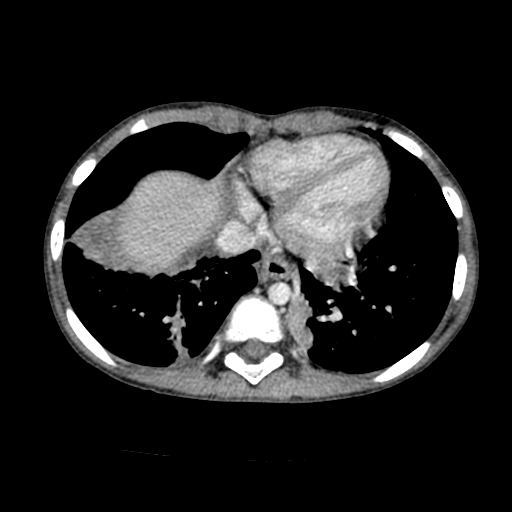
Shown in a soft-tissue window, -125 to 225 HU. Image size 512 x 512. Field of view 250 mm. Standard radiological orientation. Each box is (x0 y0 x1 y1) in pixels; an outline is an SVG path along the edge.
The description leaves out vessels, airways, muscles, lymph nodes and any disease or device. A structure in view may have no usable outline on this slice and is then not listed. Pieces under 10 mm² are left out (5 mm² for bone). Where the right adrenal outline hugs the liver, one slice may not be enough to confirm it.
Axial CT, girl aged 8, with intravenous contrast.
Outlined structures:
| Organ or tissue | Where |
|---|---|
| Spinal canal | (241 339 265 356) |
| Right lung | outline M68 244L105 272L134 274L149 282L161 274L177 284H191L200 293L202 284L210 278L209 273L222 260L235 259L253 250L258 254L250 264L255 272V284L234 301L204 347L194 355L182 341V332L188 322L182 311V295L178 293L172 313L161 318L168 327L169 334L165 340L174 350V356L166 365L138 363L103 345L74 309L62 267L64 249Z; outline M178 122L203 126L224 136L245 134L247 140L214 175H201L180 167H156L143 173L119 202L88 217L67 233L66 221L74 196L96 167L127 138Z; about 47.1 cm² on this slice |
| Left lung | outline M375 133L407 151L429 171L455 220L457 252L451 292L433 330L396 361L370 371L349 372L325 367L309 354L315 336L309 320L335 324L344 319V314L335 297L321 302L327 306L323 312L312 305L302 290V273L305 271L312 276L318 290L324 286L338 296L351 288V296L356 295L361 300L366 298L359 287V277L368 268V258L362 256V250L386 225L397 199V189L392 181V162Z with a hole M386 303L393 308L394 320L383 309Z; about 42.9 cm² on this slice |
| Heart | outline M323 132L358 134L377 144L389 165L388 197L368 237L349 255L336 259L286 255L267 246L239 214L230 193V175L243 156L265 140Z; about 39.0 cm² on this slice |
| Esophagus | outline M272 256L279 257L294 267L292 273L286 279L264 280L260 277L259 266L261 262Z; about 1.7 cm² on this slice |
| Liver | outline M158 171L181 172L202 181L219 196L224 212L212 233L176 265L161 272H141L129 266L121 255L113 223L139 181Z; about 19.4 cm² on this slice |
| Skeleton | (51 221 63 258); outline M69 310L76 316L85 329L101 346L112 361V363H108L97 356L76 335L67 318V312Z; (73 160 95 184); (132 120 146 132); outline M230 353H234L247 365H257L273 353H278L282 357V362L277 367L267 373L257 383L253 384L241 374L226 365V356Z; outline M252 298L270 305L274 309L277 317V328L281 336L277 340L264 341L255 336L248 337L243 340L228 338L227 332L232 327V319L236 308L243 301Z; outline M425 343L428 345L427 349L424 354L411 367L390 379L383 381H379L376 379L378 376L385 372L394 364Z; (390 132 421 155); (443 187 462 216); outline M460 256H462L466 262V276L461 294L459 297L456 298L453 293V284L456 263Z |
| Outer skin contour | outline M194 101L219 102L264 113L308 106L364 110L401 124L431 149L463 192L478 249V280L472 307L456 335L432 362L413 376L366 395L314 403H249L189 399L134 387L97 369L76 352L54 314L44 269L46 227L62 185L79 158L123 120L153 106Z |